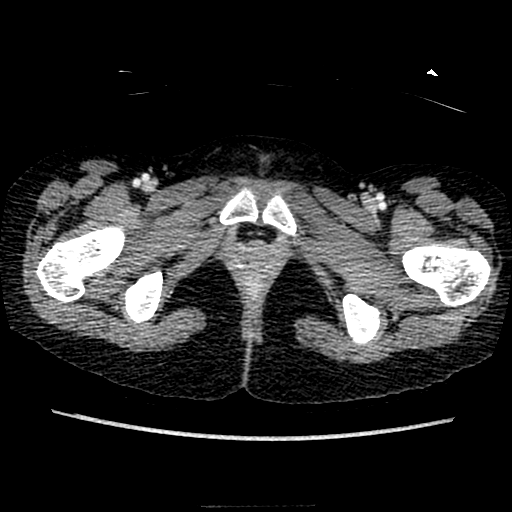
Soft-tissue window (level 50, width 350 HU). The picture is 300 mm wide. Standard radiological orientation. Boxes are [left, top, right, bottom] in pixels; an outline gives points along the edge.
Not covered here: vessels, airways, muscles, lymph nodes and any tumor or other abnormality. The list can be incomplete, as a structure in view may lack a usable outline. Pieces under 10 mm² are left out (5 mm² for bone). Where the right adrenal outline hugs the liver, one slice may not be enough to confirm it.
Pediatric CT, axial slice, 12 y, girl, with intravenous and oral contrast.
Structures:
[{"structure": "upper right femur", "location": ["outline 107,228 117,228 123,234 123,244 116,257 104,267 86,273 77,279 83,287 83,293 79,297 62,300 52,296 38,276 37,268 40,262 56,244"], "area": "area 12.6 cm²"},
{"structure": "rectum", "location": ["outline 247,256 256,256 262,258 269,264 271,269 271,277 261,293 256,297 252,297 246,293 242,287 238,275 237,263 242,258"], "area": "area 3.7 cm²"},
{"structure": "upper left femur", "location": ["outline 428,246 479,252 489,269 482,289 469,301 451,305 441,298 435,288 413,279 404,267 403,256 411,249"], "area": "area 12.5 cm²"},
{"structure": "remaining bones", "location": ["outline 158,271 162,276 162,288 158,305 151,317 137,322 131,319 126,311 126,291 141,278", "outline 245,189 249,191 253,196 255,207 257,210 257,217 255,221 242,220 230,224 222,223 219,219 224,208 231,200", "outline 276,196 279,196 286,205 294,220 294,223 296,225 296,230 294,234 288,233 275,225 264,222 263,220 264,210 271,200", "outline 348,294 357,296 379,312 377,316 379,319 378,328 373,337 365,343 357,343 348,332 342,303 344,297"]},
{"structure": "body surface (skin)", "location": ["outline 238,134 296,140 353,172 371,172 397,164 423,162 462,168 490,182 501,193 510,211 511,240 510,299 491,352 476,365 436,385 377,399 282,405 246,393 233,393 213,401 194,401 158,397 107,381 55,357 12,326 1,299 1,211 12,185 23,172 46,156 75,146 103,144 167,156"]}]